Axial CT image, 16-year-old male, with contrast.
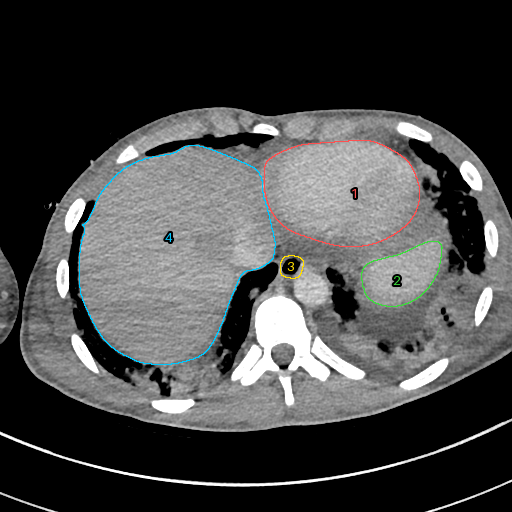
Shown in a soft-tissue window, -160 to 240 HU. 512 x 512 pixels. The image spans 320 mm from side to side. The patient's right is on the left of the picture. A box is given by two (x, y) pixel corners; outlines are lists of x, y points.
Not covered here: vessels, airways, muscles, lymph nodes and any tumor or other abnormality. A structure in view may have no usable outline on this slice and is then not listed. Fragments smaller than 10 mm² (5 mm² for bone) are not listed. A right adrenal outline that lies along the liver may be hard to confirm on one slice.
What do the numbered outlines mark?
1: heart
2: spleen
3: esophagus
4: liver
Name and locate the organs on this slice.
Right lung: outline (78, 226) (81, 227) (81, 234) (79, 237) (79, 244) (77, 247) (77, 282) (72, 288) (70, 283) (69, 260) (74, 232); outline (80, 304) (87, 314) (89, 321) (97, 336) (118, 355) (127, 358) (133, 363) (132, 365) (126, 367) (120, 376) (115, 375) (102, 365) (88, 348) (84, 337) (84, 330) (78, 326) (74, 317) (74, 311); (84, 205)-(91, 218); (150, 141)-(183, 154); outline (246, 132) (249, 134) (264, 134) (267, 136) (267, 138) (256, 146) (248, 145) (245, 143) (238, 143) (236, 145) (229, 145) (226, 147) (213, 147) (211, 145) (205, 145) (198, 141) (205, 136) (223, 138) (225, 136) (232, 136) (235, 134) (242, 134); outline (267, 266) (271, 269) (271, 280) (264, 288) (253, 286) (249, 290) (247, 295) (251, 302) (249, 325) (245, 337) (239, 347) (234, 351) (226, 347) (222, 342) (222, 328) (232, 307) (232, 301) (242, 278) (250, 272) (261, 270); (224, 356)-(232, 369); 17.8 cm². Liver at outline (188, 145) (215, 150) (259, 172) (275, 241) (274, 254) (265, 265) (247, 270) (240, 276) (219, 330) (203, 354) (178, 363) (143, 363) (111, 347) (96, 329) (84, 305) (79, 287) (82, 224) (88, 219) (101, 191) (123, 168) (138, 160) (169, 154); 124.2 cm². The heart is at outline (348, 140) (377, 142) (409, 162) (419, 185) (419, 201) (410, 221) (386, 239) (362, 246) (333, 245) (287, 229) (275, 218) (266, 200) (266, 161) (297, 145); 53.1 cm². The spinal canal is at outline (278, 344) (288, 344) (293, 349) (292, 358) (285, 364) (278, 363) (272, 355) (273, 349). The esophagus is at outline (288, 255) (298, 256) (303, 260) (302, 270) (298, 277) (285, 277) (280, 273) (280, 262) (284, 256); 1.9 cm². Left lung: outline (338, 287) (344, 290) (349, 290) (353, 293) (353, 297) (356, 301) (357, 307) (352, 317) (343, 317) (334, 308) (332, 295) (334, 289); outline (412, 140) (426, 143) (442, 153) (457, 168) (469, 187) (469, 194) (476, 200) (481, 213) (485, 243) (483, 268) (479, 273) (450, 262) (449, 253) (454, 246) (448, 220) (436, 207) (439, 195) (434, 190) (439, 185) (437, 172) (413, 151) (410, 147); 18.2 cm². Spleen: outline (427, 241) (438, 241) (441, 244) (441, 257) (437, 274) (419, 297) (402, 305) (386, 306) (375, 303) (366, 296) (362, 286) (361, 272) (367, 263) (399, 254); 14.4 cm². Bones at outline (63, 259) (66, 261) (68, 267) (68, 288) (65, 295) (62, 297) (56, 285) (56, 272) (59, 263); outline (79, 198) (84, 202) (84, 208) (74, 228) (69, 232) (66, 230) (65, 227) (65, 216) (70, 206); outline (74, 334) (79, 337) (87, 348) (98, 370) (96, 372) (87, 367) (75, 352) (71, 343) (71, 338); (117, 146)-(137, 162); outline (164, 399) (191, 399) (194, 403) (186, 410) (179, 413) (163, 412) (156, 409) (152, 405) (152, 402) (154, 400); outline (279, 295) (292, 300) (300, 308) (305, 327) (310, 334) (311, 349) (317, 336) (338, 357) (361, 370) (363, 376) (359, 379) (349, 378) (311, 350) (309, 352) (312, 356) (329, 371) (327, 377) (324, 380) (314, 377) (301, 365) (291, 370) (288, 367) (294, 357) (294, 347) (287, 342) (281, 342) (270, 350) (271, 358) (278, 367) (276, 371) (267, 369) (248, 385) (243, 385) (239, 379) (233, 380) (234, 370) (253, 345) (261, 350) (258, 359) (263, 356) (264, 348) (256, 335) (256, 311) (265, 300); (254, 124)-(277, 135); outline (280, 376) (287, 376) (290, 379) (291, 392) (294, 399) (293, 402) (289, 405) (285, 401) (284, 388) (279, 379); outline (401, 122) (412, 124) (426, 131) (431, 136) (431, 139) (425, 141) (401, 133) (397, 129) (398, 125); outline (441, 359) (446, 359) (447, 365) (437, 377) (414, 389) (408, 390) (401, 387) (400, 384) (403, 381) (415, 376); outline (465, 161) (468, 161) (477, 170) (481, 178) (481, 189) (478, 190) (472, 188) (462, 176) (460, 167) (462, 163); outline (487, 287) (491, 289) (492, 298) (486, 314) (477, 325) (475, 322) (475, 309) (482, 292); outline (488, 221) (491, 221) (493, 223) (496, 228) (498, 236) (497, 249) (495, 255) (493, 256) (488, 251) (484, 234) (484, 228). Skin surface at outline (208, 107) (239, 108) (265, 115) (337, 108) (390, 110) (425, 118) (458, 138) (485, 166) (510, 208) (510, 354) (449, 387) (370, 417) (325, 425) (291, 425) (233, 433) (165, 427) (107, 413) (71, 399) (38, 378) (26, 364) (17, 340) (13, 336) (1, 340) (0, 337) (1, 254) (15, 273) (23, 278) (40, 251) (54, 207) (96, 158) (116, 140) (145, 124) (176, 112).